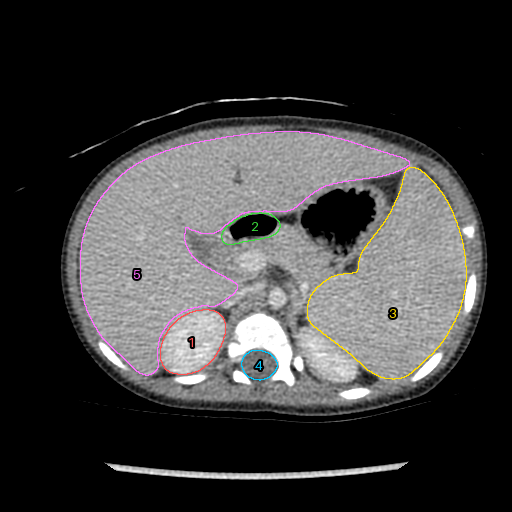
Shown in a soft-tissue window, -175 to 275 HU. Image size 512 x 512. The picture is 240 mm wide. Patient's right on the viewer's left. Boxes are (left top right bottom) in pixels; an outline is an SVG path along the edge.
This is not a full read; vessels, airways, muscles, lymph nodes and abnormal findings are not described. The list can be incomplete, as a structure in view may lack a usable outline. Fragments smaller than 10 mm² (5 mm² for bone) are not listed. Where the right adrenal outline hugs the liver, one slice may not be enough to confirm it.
Transverse CT slice, 2-year-old boy, contrast-enhanced.
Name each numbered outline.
1: right kidney
2: duodenum
3: spleen
4: spinal canal
5: liver
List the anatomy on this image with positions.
| Organ or tissue | Where |
|---|---|
| Liver | outline M274 131L310 132L341 138L400 156L408 160L409 165L382 176L326 185L287 211L242 213L214 233H200L186 227L184 239L191 254L205 266L235 282L237 289L215 306L202 305L175 316L159 338L157 369L148 375L139 373L101 337L82 297L81 242L94 206L122 173L150 156L193 142Z |
| Right kidney | outline M202 309L214 310L224 319L225 334L219 350L214 358L198 371L187 374L169 372L160 360V347L164 335L178 318L189 312Z |
| Duodenum | (221 212 280 244) |
| Pancreas | outline M286 226L294 228L327 261L331 268V272L327 276L317 283L311 284L292 264L259 249L245 250L239 259L241 268L236 272L230 269V256L234 250L252 242L272 238Z |
| Spinal canal | (241 350 277 380) |
| Left kidney | (296 327 359 383) |
| Stomach | outline M348 183H364L375 187L384 200V212L358 254L351 261L343 263L328 258L305 238L297 223V213L302 204L321 190Z |
| Spleen | outline M409 167L424 172L447 200L463 243L466 281L459 312L440 345L411 373L392 379L367 370L314 327L307 317V304L312 292L323 281L357 270L362 250L390 212L404 172Z |
| Bones | outline M100 342L105 344L114 353L125 367L124 368L115 364L103 353L99 346Z; (176 374 204 384); outline M257 313H262L274 319L286 336L292 354L289 364V370L294 378L292 385H288L281 379L275 380L272 377L277 371L279 364L274 354L264 347L260 346L248 349L244 353L233 357L228 352L229 344L240 343L235 332L238 323Z; (233 371 249 383); (294 356 303 370); (340 388 368 399); (412 353 441 380); (462 226 474 237); (464 275 476 311) |
| Skin surface | outline M262 114L336 118L399 132L439 153L465 183L483 225L487 254L485 293L479 319L464 352L448 374L428 392L395 405L334 416L180 409L149 401L119 384L95 362L79 339L64 301L61 253L72 212L95 176L125 151L168 130L209 118Z |